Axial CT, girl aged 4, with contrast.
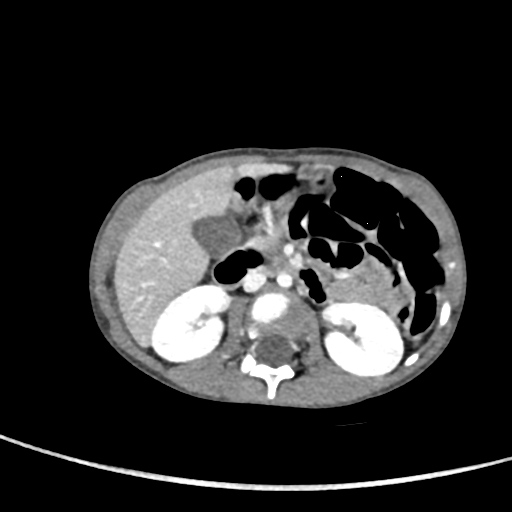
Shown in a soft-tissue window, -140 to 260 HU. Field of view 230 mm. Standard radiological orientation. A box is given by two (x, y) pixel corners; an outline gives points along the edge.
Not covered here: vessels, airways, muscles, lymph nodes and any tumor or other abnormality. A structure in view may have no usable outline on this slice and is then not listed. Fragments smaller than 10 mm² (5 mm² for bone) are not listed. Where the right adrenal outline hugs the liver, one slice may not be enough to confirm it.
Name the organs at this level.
Liver, gallbladder, stomach, pancreas, duodenum, small bowel, large bowel, right kidney and left kidney.
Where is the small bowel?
At (228, 176)-(256, 212); outline (308, 191) (323, 193) (326, 204) (369, 237) (394, 264) (407, 290) (407, 298) (393, 313) (369, 301) (331, 299) (322, 272) (304, 260) (295, 244) (277, 235) (276, 216) (287, 211) (299, 194).
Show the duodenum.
Outline (244, 245) (250, 245) (260, 250) (269, 257) (270, 261) (266, 266) (248, 273) (236, 288) (229, 290) (213, 280) (211, 268) (215, 263) (230, 252); (241, 206)-(263, 233); (275, 193)-(293, 211); (295, 266)-(328, 305).
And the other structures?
Liver: outline (240, 163) (279, 163) (289, 168) (271, 173) (236, 175) (221, 211) (201, 213) (189, 221) (188, 235) (203, 252) (207, 263) (196, 281) (163, 306) (151, 327) (149, 343) (142, 347) (126, 325) (115, 288) (115, 263) (124, 240) (150, 205) (175, 185) (207, 170)
Gallbladder: (190, 214)-(241, 259)
Stomach: (306, 164)-(332, 190)
Pancreas: (251, 235)-(280, 249)
Large bowel: (257, 172)-(297, 202); outline (336, 165) (357, 166) (395, 183) (421, 205) (439, 231) (445, 290) (435, 323) (420, 340) (407, 339) (396, 320) (397, 310) (410, 294) (395, 262) (373, 238) (328, 203)
Right kidney: outline (208, 284) (222, 287) (230, 298) (227, 308) (219, 314) (224, 325) (218, 345) (209, 353) (187, 361) (171, 361) (160, 356) (151, 344) (152, 331) (158, 318) (179, 295) (197, 286)
Left kidney: outline (333, 303) (370, 304) (382, 310) (391, 319) (401, 336) (403, 353) (399, 362) (390, 371) (380, 375) (357, 375) (342, 369) (334, 362) (326, 348) (326, 334) (340, 331) (352, 340) (355, 335) (347, 326) (334, 324) (323, 317) (324, 308)
Bone: outline (248, 354) (254, 359) (257, 365) (264, 364) (271, 368) (278, 368) (283, 365) (288, 365) (293, 371) (293, 375) (290, 378) (281, 379) (278, 382) (275, 388) (275, 394) (272, 398) (269, 398) (267, 396) (268, 384) (262, 377) (254, 376) (251, 375) (249, 372) (242, 371) (242, 362); (252, 294)-(288, 322); (405, 354)-(417, 365); (440, 302)-(449, 325)
Body surface (skin): outline (240, 147) (349, 150) (413, 171) (439, 192) (457, 226) (465, 259) (466, 284) (455, 329) (441, 353) (422, 372) (391, 391) (342, 407) (304, 409) (222, 404) (192, 397) (154, 379) (111, 346) (96, 322) (88, 287) (92, 247) (108, 211) (127, 189) (146, 178) (203, 154)